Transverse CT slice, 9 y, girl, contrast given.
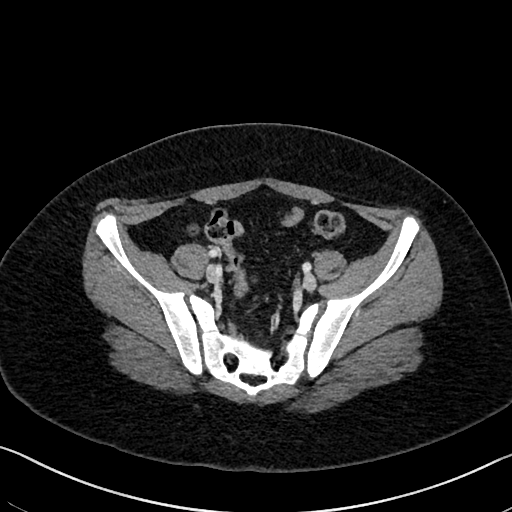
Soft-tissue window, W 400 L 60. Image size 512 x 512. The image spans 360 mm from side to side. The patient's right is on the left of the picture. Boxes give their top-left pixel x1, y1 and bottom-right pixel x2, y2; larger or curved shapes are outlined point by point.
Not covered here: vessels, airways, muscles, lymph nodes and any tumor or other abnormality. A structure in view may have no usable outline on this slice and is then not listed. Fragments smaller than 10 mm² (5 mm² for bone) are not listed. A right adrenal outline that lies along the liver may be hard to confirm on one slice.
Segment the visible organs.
Large intestine: x1=186 y1=222 x2=200 y2=236; outline [214, 208, 224, 208, 231, 219, 238, 221, 243, 226, 243, 233, 232, 240, 233, 249, 244, 256, 239, 264, 245, 272, 247, 293, 242, 299, 238, 298, 235, 294, 233, 285, 235, 278, 234, 274, 230, 271, 226, 271, 225, 269, 229, 263, 227, 255, 217, 244, 208, 239, 204, 230, 204, 226, 209, 220, 210, 214]; x1=249 y1=274 x2=259 y2=284; x1=281 y1=205 x2=304 y2=226; x1=311 y1=210 x2=345 y2=238; 15.8 cm²
Rectum: x1=246 y1=314 x2=257 y2=325
Bones: outline [107, 215, 115, 218, 123, 251, 132, 267, 143, 279, 162, 292, 183, 292, 183, 300, 196, 327, 201, 358, 200, 373, 192, 372, 184, 364, 157, 298, 122, 265, 96, 232, 98, 223]; outline [192, 295, 211, 306, 215, 326, 221, 335, 269, 353, 269, 366, 274, 372, 289, 359, 287, 346, 297, 332, 302, 314, 311, 305, 317, 304, 317, 312, 304, 335, 306, 344, 303, 351, 303, 368, 294, 382, 276, 383, 249, 394, 244, 389, 217, 378, 206, 364, 202, 339, 204, 331, 190, 302] with a hole [227, 351, 236, 354, 240, 360, 237, 369, 231, 374, 227, 372, 222, 362, 222, 356] with a hole [241, 372, 261, 373, 267, 377, 267, 381, 255, 387, 250, 386, 239, 379, 238, 375]; outline [407, 217, 415, 220, 418, 230, 401, 263, 379, 287, 357, 305, 327, 363, 318, 374, 311, 376, 307, 369, 308, 352, 314, 338, 316, 325, 325, 312, 328, 301, 357, 295, 379, 276, 391, 257, 402, 224]
Skin surface: outline [248, 122, 309, 126, 355, 138, 406, 162, 457, 202, 493, 253, 510, 287, 509, 407, 449, 439, 391, 459, 333, 471, 270, 474, 164, 465, 132, 457, 55, 427, 34, 414, 9, 391, 0, 377, 0, 259, 30, 221, 75, 180, 115, 158, 186, 130]